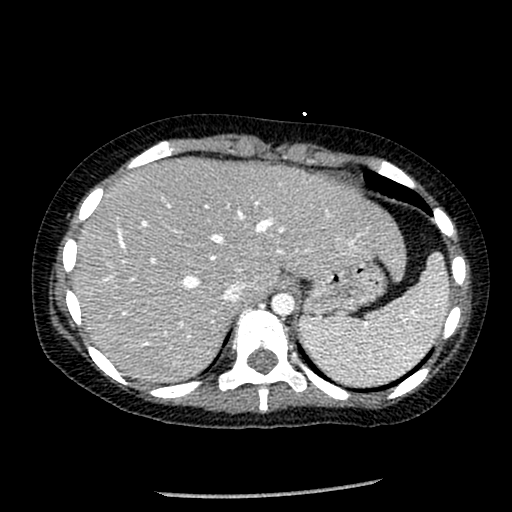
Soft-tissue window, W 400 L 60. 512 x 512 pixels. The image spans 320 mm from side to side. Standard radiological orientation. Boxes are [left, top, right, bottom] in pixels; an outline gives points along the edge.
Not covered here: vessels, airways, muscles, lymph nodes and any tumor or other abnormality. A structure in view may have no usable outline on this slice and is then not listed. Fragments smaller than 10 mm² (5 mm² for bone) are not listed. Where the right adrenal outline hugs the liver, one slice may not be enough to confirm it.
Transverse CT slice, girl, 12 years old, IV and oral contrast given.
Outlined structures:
Spinal canal at [248, 348, 277, 375]. Left lung: outline 367,172 373,172 411,190 418,195 426,204 427,209 423,209 413,203 404,201 402,199 398,199 396,197 391,197 381,192 368,183 365,178 365,174. Esophagus: [275, 273, 299, 291]. Liver: outline 182,156 281,163 355,188 381,206 398,226 406,246 403,277 396,283 386,265 377,257 317,279 303,279 282,271 263,298 232,318 215,357 193,377 177,382 150,382 124,373 98,348 82,317 73,279 80,234 104,194 119,178 146,164. The spleen is at outline 433,251 443,255 450,299 439,334 428,352 407,372 381,385 351,387 324,374 301,342 299,317 362,318 415,285. Stomach: outline 371,260 380,264 388,279 387,290 378,300 350,314 322,315 301,311 304,294 309,284. Bones: [62, 239, 77, 271]; outline 68,290 72,292 77,299 81,318 79,324 74,321 67,307 66,294; outline 98,188 100,188 103,192 101,198 93,211 85,219 81,220 79,218 79,211 81,205 84,200 94,190; outline 90,346 99,351 112,364 126,383 124,384 114,379 95,363 89,354 88,348; outline 161,142 167,142 168,146 172,148 171,153 169,155 160,157 139,166 128,167 135,158; [151, 382, 199, 398]; outline 250,309 269,312 282,325 287,341 287,361 296,372 303,376 306,383 306,387 302,391 297,392 283,380 256,384 245,382 232,389 220,389 220,376 229,372 236,362 237,350 233,346 237,337 238,322 241,314 with a hole 260,345 271,350 278,358 278,363 265,375 246,363 247,357; [258, 388, 268, 410]; outline 301,364 326,382 345,391 348,394 347,397 345,399 336,399 328,395 311,381 301,366; outline 382,162 387,162 403,172 413,182 413,186 411,187 405,185 379,173 378,171; outline 424,368 428,371 425,377 415,387 401,395 392,398 389,397 404,380; [434, 209, 453, 235]; [444, 307, 460, 337]; [452, 256, 465, 284]. Skin surface at outline 199,113 315,122 365,130 414,152 434,166 461,193 485,242 489,295 483,323 465,367 433,406 407,421 375,427 334,423 266,429 190,427 124,411 74,382 48,358 34,323 31,271 38,230 54,195 86,157 110,140 156,120.